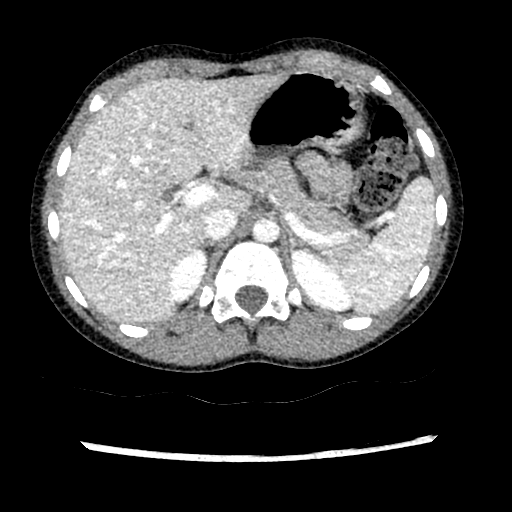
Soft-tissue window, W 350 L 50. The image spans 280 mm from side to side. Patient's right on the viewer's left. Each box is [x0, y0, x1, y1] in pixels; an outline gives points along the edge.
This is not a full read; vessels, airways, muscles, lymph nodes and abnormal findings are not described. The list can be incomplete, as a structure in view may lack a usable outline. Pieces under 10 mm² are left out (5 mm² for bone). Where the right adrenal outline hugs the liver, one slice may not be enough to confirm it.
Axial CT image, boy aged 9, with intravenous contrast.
Outlined structures:
[{"structure": "spinal canal", "location": ["[235, 284, 267, 311]"]},
{"structure": "liver", "location": ["outline 281,71 287,72 256,104 245,126 248,157 241,174 251,193 251,203 232,231 185,253 170,266 162,282 162,292 169,303 178,307 173,318 159,324 131,324 104,317 85,297 68,267 60,219 69,165 93,117 109,102 146,80 219,79"], "area": "106.1 cm²"},
{"structure": "spleen", "location": ["outline 421,176 430,180 434,190 433,228 423,264 391,306 380,313 358,315 353,310 352,298 343,278 324,258 369,242 391,219 408,183"], "area": "22.3 cm²"},
{"structure": "stomach", "location": ["outline 295,71 324,74 355,89 361,104 359,135 334,150 324,151 306,145 286,157 262,165 254,159 248,146 249,123 260,103"], "area": "23.1 cm²"},
{"structure": "pancreas", "location": ["outline 282,160 288,161 301,189 311,200 364,230 370,238 360,245 336,253 324,253 317,250 313,245 344,242 356,236 358,231 354,228 337,232 319,232 307,229 287,213 284,205 274,195 261,189 252,181 251,176 254,172"], "area": "10.4 cm²"},
{"structure": "small intestine", "location": ["outline 308,149 343,160 351,166 353,178 350,202 347,207 341,209 332,207 309,194 298,177 293,164 294,156"], "area": "7.6 cm²"},
{"structure": "large intestine", "location": ["outline 384,102 396,107 407,123 419,164 395,200 388,207 377,211 375,220 369,224 355,205 352,194 359,166 368,149 367,131 370,121 376,108"], "area": "14.9 cm²"},
{"structure": "left adrenal gland", "location": ["[285, 228, 300, 252]"]},
{"structure": "right kidney", "location": ["[164, 250, 206, 303]"], "area": "4.6 cm²"},
{"structure": "left kidney", "location": ["outline 302,249 313,254 338,274 351,301 348,308 341,311 324,309 316,304 302,289 296,279 292,266 294,253"], "area": "6.7 cm²"},
{"structure": "bones", "location": ["[48, 211, 60, 238]", "[57, 147, 71, 175]", "[65, 277, 87, 306]", "[90, 95, 105, 111]", "[120, 324, 147, 338]", "outline 251,242 266,246 279,259 287,279 284,297 289,312 285,319 271,315 257,316 267,301 268,293 264,287 250,283 240,286 234,294 236,303 249,317 236,315 219,322 212,313 214,299 205,305 200,305 199,298 205,286 209,287 214,295 216,294 216,276 230,250 238,244", "[288, 288, 300, 304]", "[343, 317, 371, 330]", "[371, 76, 390, 94]", "[410, 266, 429, 296]", "[416, 129, 434, 156]", "[435, 195, 446, 225]"]},
{"structure": "skin surface", "location": ["outline 291,38 334,40 374,57 409,89 444,134 459,175 463,222 453,264 438,294 416,320 392,338 362,355 324,367 244,363 214,371 168,371 128,361 98,347 81,335 55,307 40,281 32,256 32,191 38,166 49,143 88,84 106,67 131,52 157,44 242,52"]}]